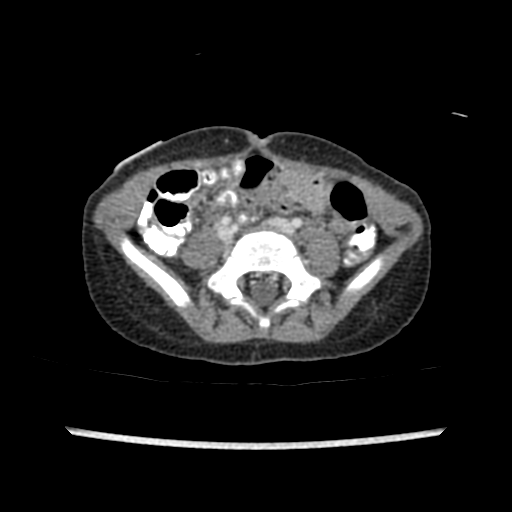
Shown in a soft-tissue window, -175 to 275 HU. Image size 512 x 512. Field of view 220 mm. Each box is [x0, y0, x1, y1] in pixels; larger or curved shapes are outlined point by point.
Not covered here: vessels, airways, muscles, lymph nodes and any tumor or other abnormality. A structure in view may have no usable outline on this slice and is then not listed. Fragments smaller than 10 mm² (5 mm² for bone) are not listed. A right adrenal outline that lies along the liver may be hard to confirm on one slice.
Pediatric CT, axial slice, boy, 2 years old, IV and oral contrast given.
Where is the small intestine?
Outline 256,150 264,151 286,165 315,170 328,176 324,201 329,210 345,223 344,236 341,238 334,233 323,219 298,211 290,215 268,213 258,223 246,226 241,226 228,211 183,238 168,235 161,229 152,216 152,208 161,195 154,185 159,174 181,167 200,170 220,168.
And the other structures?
Large intestine: outline 151,186 153,186 159,194 151,206 151,218 165,235 179,240 185,240 178,246 176,252 171,256 161,255 152,249 143,239 138,229 137,219 147,192; outline 342,178 353,180 365,191 375,223 375,244 372,253 366,259 351,265 345,265 343,262 344,243 349,231 348,225 330,208 327,202 328,188 334,181
Skeleton: outline 124,239 126,239 140,253 173,278 181,286 189,299 185,305 177,305 165,290 150,275 125,254 122,249 122,243; outline 260,231 272,231 285,236 295,248 304,269 317,278 320,285 296,306 276,311 279,305 288,300 286,296 292,283 289,278 275,270 247,271 236,280 236,285 242,300 251,307 254,315 243,305 233,304 220,292 215,291 208,285 208,280 225,264 243,236; [260, 319, 268, 325]; [348, 259, 381, 290]
Outer skin contour: outline 214,126 240,128 259,134 297,132 323,138 356,154 417,195 430,225 430,273 419,309 398,333 372,349 346,357 237,366 159,353 124,338 108,325 92,301 84,274 82,221 88,200 112,170 132,154 167,138